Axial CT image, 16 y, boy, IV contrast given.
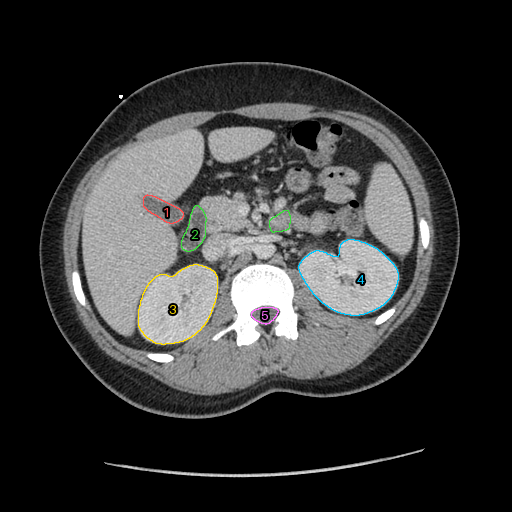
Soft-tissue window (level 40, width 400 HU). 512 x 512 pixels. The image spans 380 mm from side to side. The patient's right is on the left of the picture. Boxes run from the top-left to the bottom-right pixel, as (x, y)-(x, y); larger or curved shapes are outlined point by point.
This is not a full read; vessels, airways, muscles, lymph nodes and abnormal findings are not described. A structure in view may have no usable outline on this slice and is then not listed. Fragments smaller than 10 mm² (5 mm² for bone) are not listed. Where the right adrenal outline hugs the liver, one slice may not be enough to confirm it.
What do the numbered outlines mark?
1: gallbladder
2: duodenum
3: right kidney
4: left kidney
5: spinal canal
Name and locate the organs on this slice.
Liver: outline (189, 128) (197, 130) (203, 141) (201, 162) (192, 180) (173, 199) (145, 192) (140, 200) (147, 213) (172, 230) (176, 256) (144, 286) (137, 299) (133, 330) (124, 334) (102, 316) (92, 294) (83, 251) (82, 222) (86, 206) (98, 180) (118, 155) (137, 144); (208, 128)-(274, 162)
Right kidney: outline (193, 264) (210, 268) (217, 276) (217, 293) (211, 313) (201, 329) (191, 337) (174, 343) (155, 343) (147, 338) (138, 326) (138, 309) (142, 294) (155, 276) (172, 276)
Gallbladder: outline (147, 194) (155, 196) (179, 208) (183, 212) (182, 218) (176, 222) (169, 223) (148, 211) (143, 206) (143, 197)
Duodenum: (181, 205)-(206, 251); (269, 210)-(290, 232)
Pancreas: (201, 192)-(248, 233)
Spinal canal: (251, 307)-(278, 324)
Small intestine: (287, 165)-(360, 202)
Large intestine: (291, 119)-(345, 168); (329, 198)-(364, 237)
Left kidney: outline (347, 239) (359, 240) (377, 248) (394, 264) (398, 272) (397, 284) (391, 297) (380, 307) (359, 315) (340, 313) (322, 303) (309, 289) (298, 269) (301, 260) (315, 250) (337, 256) (340, 244)
Spleen: outline (379, 162) (387, 162) (391, 165) (410, 203) (412, 241) (404, 255) (385, 245) (371, 231) (366, 221) (366, 196) (374, 168)
Skeleton: outline (74, 272) (79, 277) (79, 282) (84, 297) (83, 303) (79, 301) (74, 291) (74, 285) (72, 281) (72, 275); (148, 354)-(172, 362); outline (262, 264) (282, 270) (291, 282) (293, 289) (291, 307) (296, 315) (297, 337) (292, 339) (277, 335) (275, 327) (279, 323) (276, 319) (280, 311) (275, 306) (264, 304) (250, 312) (251, 318) (257, 322) (255, 330) (259, 333) (253, 342) (238, 345) (238, 336) (234, 328) (228, 329) (214, 339) (237, 319) (231, 295) (235, 277) (249, 266); (375, 309)-(394, 324); (420, 220)-(429, 247)
Outer skin contour: outline (228, 62) (275, 62) (330, 74) (370, 95) (408, 123) (432, 149) (451, 187) (459, 224) (457, 262) (445, 302) (425, 344) (407, 366) (385, 381) (361, 391) (331, 397) (276, 391) (223, 415) (195, 419) (172, 417) (140, 409) (117, 396) (91, 373) (71, 348) (46, 299) (40, 269) (40, 235) (46, 211) (62, 178) (95, 130) (120, 101) (168, 74)